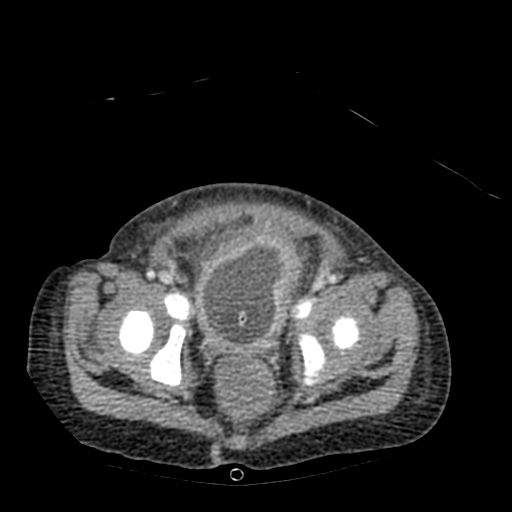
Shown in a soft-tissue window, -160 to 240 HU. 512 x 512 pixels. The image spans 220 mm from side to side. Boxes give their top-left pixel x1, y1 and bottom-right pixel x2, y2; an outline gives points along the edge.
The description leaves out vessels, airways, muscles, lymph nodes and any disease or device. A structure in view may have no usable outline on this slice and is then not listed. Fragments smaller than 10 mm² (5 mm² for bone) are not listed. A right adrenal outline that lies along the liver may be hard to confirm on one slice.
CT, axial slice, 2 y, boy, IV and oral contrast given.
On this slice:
Bladder at outline [260, 234, 279, 236, 291, 246, 297, 262, 295, 274, 275, 332, 251, 349, 227, 348, 210, 341, 201, 329, 197, 307, 199, 274, 208, 260, 230, 252]. The rectum is at outline [231, 352, 247, 352, 260, 357, 269, 366, 275, 378, 275, 392, 271, 403, 262, 413, 250, 420, 241, 420, 229, 414, 220, 404, 216, 394, 213, 380, 215, 365, 222, 356]. Head of the right femur: outline [130, 310, 139, 310, 146, 313, 150, 317, 153, 326, 151, 341, 148, 347, 140, 353, 130, 353, 125, 350, 120, 343, 118, 337, 121, 321, 125, 314]. Head of the left femur: x1=334 y1=318 x2=356 y2=346. The remaining bones are at outline [176, 324, 181, 326, 185, 331, 179, 353, 179, 367, 181, 376, 179, 383, 176, 385, 170, 385, 158, 381, 152, 377, 150, 371, 150, 363, 154, 356, 168, 342, 170, 331, 172, 327]; x1=164 y1=294 x2=189 y2=319; x1=297 y1=301 x2=311 y2=317; outline [302, 335, 312, 336, 316, 340, 323, 352, 324, 361, 321, 367, 314, 372, 316, 375, 312, 375, 309, 378, 313, 380, 311, 383, 307, 383, 305, 381, 305, 379, 308, 376, 305, 373, 305, 360, 302, 352, 302, 347, 300, 344]. Body surface (skin): outline [217, 182, 276, 184, 329, 204, 366, 231, 426, 290, 441, 315, 451, 364, 445, 405, 427, 432, 397, 447, 325, 457, 278, 469, 185, 469, 133, 460, 96, 449, 75, 436, 61, 421, 36, 386, 28, 366, 30, 317, 42, 284, 56, 269, 102, 251, 125, 223, 152, 204, 180, 191].